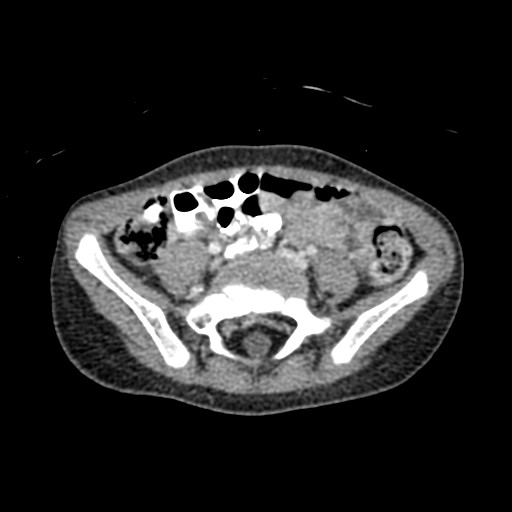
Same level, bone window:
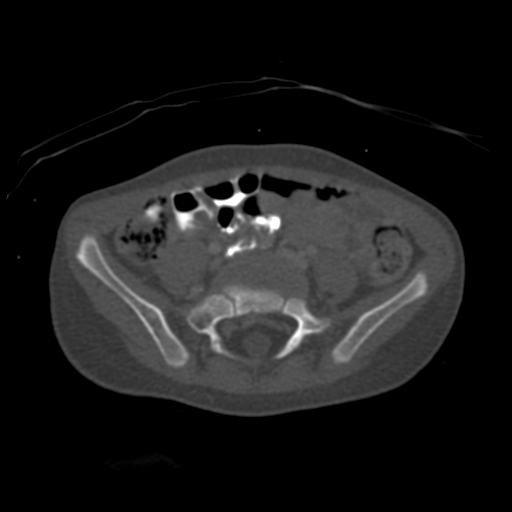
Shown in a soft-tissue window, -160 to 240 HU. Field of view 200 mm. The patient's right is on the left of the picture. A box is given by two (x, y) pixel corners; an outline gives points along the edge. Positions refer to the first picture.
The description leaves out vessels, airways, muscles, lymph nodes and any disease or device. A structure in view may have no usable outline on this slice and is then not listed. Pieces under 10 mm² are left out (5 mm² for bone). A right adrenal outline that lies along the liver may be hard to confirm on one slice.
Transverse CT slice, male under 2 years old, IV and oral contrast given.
Structures:
[{"structure": "large intestine", "location": ["outline (160, 190) (167, 193) (178, 234) (157, 263) (145, 266) (137, 265) (118, 254) (113, 242) (114, 232) (145, 198)", "outline (390, 221) (398, 223) (410, 240) (413, 247) (412, 258) (405, 274) (400, 279) (384, 285) (369, 285) (364, 279) (364, 272) (374, 256) (374, 250) (370, 242) (371, 230) (375, 224)"]},
{"structure": "small intestine", "location": ["outline (246, 169) (345, 186) (377, 202) (395, 218) (371, 224) (368, 245) (373, 254) (361, 271) (343, 255) (313, 241) (298, 249) (280, 237) (270, 247) (227, 260) (221, 245) (214, 239) (181, 240) (169, 191) (228, 178)"]},
{"structure": "bones", "location": ["outline (86, 234) (95, 237) (102, 255) (113, 272) (138, 295) (162, 311) (169, 328) (189, 355) (182, 366) (174, 367) (166, 362) (152, 336) (133, 309) (76, 258) (80, 241)", "outline (240, 284) (251, 289) (275, 291) (285, 300) (291, 297) (300, 298) (312, 315) (319, 319) (327, 319) (329, 325) (318, 333) (306, 335) (297, 347) (283, 357) (277, 358) (276, 355) (297, 327) (298, 323) (293, 317) (279, 310) (250, 311) (238, 316) (225, 317) (214, 327) (221, 346) (233, 356) (218, 353) (211, 348) (210, 337) (196, 331) (186, 318) (190, 310) (207, 296) (222, 293) (226, 286)", "outline (419, 271) (422, 271) (426, 277) (427, 290) (425, 294) (406, 303) (390, 315) (363, 341) (347, 362) (335, 363) (331, 354) (332, 350) (358, 318) (364, 312) (396, 294)"]},
{"structure": "skin surface", "location": ["outline (264, 144) (308, 146) (345, 158) (415, 194) (448, 220) (462, 251) (463, 285) (455, 317) (432, 357) (409, 379) (381, 393) (267, 415) (229, 414) (169, 399) (123, 393) (86, 377) (64, 353) (51, 314) (52, 258) (60, 226) (69, 209) (88, 194) (138, 176) (184, 154) (215, 146)"]}]